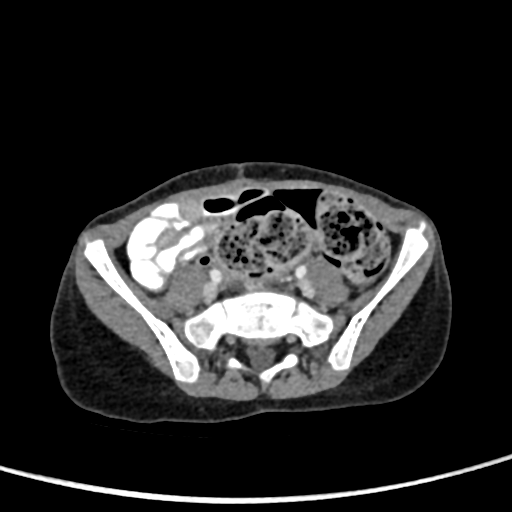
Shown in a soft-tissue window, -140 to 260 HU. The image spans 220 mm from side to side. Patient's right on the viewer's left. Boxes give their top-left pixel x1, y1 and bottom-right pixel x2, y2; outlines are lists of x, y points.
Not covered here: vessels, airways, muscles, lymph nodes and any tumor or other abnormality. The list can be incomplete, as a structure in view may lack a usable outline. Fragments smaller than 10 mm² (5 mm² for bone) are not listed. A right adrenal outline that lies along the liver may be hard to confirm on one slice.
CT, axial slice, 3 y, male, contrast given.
Anatomy:
The small intestine is at outline [247, 185, 264, 187, 268, 191, 237, 207, 211, 234, 210, 248, 179, 263, 162, 291, 146, 289, 134, 279, 129, 269, 126, 246, 138, 221, 171, 200]; about 12.7 cm² on this slice. Large intestine at x1=196 y1=252 x2=211 y2=267; outline [286, 185, 341, 190, 371, 211, 385, 226, 390, 242, 389, 261, 382, 273, 370, 283, 356, 283, 313, 250, 293, 269, 270, 279, 244, 280, 224, 269, 215, 257, 214, 245, 228, 219, 241, 206, 265, 196, 275, 187]; about 23.9 cm² on this slice. Skeleton: outline [96, 240, 103, 242, 108, 257, 117, 273, 139, 302, 155, 318, 163, 322, 179, 342, 195, 357, 199, 370, 194, 381, 182, 381, 176, 378, 165, 350, 142, 315, 102, 277, 87, 258, 84, 253, 86, 245, 88, 242]; outline [254, 294, 273, 294, 277, 298, 284, 295, 292, 298, 296, 306, 303, 303, 327, 316, 332, 323, 331, 331, 325, 340, 311, 346, 305, 345, 297, 334, 290, 332, 265, 338, 225, 332, 218, 337, 211, 349, 199, 347, 186, 336, 186, 322, 212, 305]; x1=230 y1=359 x2=245 y2=370; outline [290, 354, 293, 354, 297, 359, 291, 367, 280, 369, 268, 381, 264, 380, 260, 376, 266, 370, 281, 363]; outline [422, 222, 425, 226, 421, 234, 427, 242, 427, 247, 414, 264, 370, 311, 359, 331, 348, 367, 345, 369, 335, 369, 328, 360, 334, 346, 352, 318, 376, 296, 390, 277, 402, 249, 407, 230, 410, 228, 419, 228]. The outer skin contour is at outline [244, 161, 292, 163, 346, 176, 416, 207, 430, 219, 441, 243, 452, 304, 447, 346, 435, 371, 419, 388, 388, 403, 318, 412, 267, 413, 214, 424, 133, 423, 97, 415, 78, 406, 65, 393, 56, 373, 50, 321, 62, 273, 80, 233, 99, 215, 178, 174, 215, 164].